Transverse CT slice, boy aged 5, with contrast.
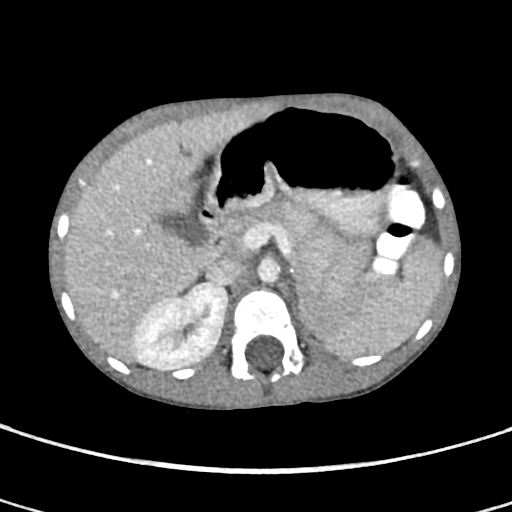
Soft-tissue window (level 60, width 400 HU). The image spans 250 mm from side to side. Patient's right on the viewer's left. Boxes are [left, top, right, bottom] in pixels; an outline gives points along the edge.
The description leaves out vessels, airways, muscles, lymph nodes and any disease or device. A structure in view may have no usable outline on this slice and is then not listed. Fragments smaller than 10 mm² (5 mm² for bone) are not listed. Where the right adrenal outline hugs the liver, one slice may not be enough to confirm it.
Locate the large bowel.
Outline 210,155 212,155 214,159 205,201 196,209 193,210 198,168 202,161; outline 398,170 408,172 415,178 415,188 423,203 425,217 420,232 401,258 398,273 391,277 373,271 370,263 376,254 376,239 386,223 388,195; area 9.5 cm².
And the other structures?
Vertebral canal: [244, 334, 283, 369]
Liver: outline 256,100 280,100 284,103 232,132 201,161 196,171 190,211 156,211 150,216 155,224 186,248 198,250 207,245 212,262 201,269 190,285 158,301 136,321 130,338 135,362 127,364 116,359 84,331 66,289 65,247 72,214 82,192 100,166 138,134 167,122; area 57.1 cm²
Gallbladder: [151, 213, 209, 248]; area 3.2 cm²
Spleen: outline 421,236 434,241 442,253 441,285 422,323 407,339 386,353 344,360 329,352 322,345 324,340 349,325 372,300 402,281 402,260 413,242; area 15.8 cm²
Stomach: outline 290,104 353,112 377,125 391,140 398,164 387,195 385,220 376,235 364,239 348,237 278,190 262,205 224,214 215,211 208,203 216,153 222,143 242,127; area 42.5 cm²
Pancreas: outline 276,199 282,199 285,201 286,209 284,219 281,222 262,221 255,223 250,226 242,235 241,243 244,250 253,256 251,263 247,266 244,266 229,258 225,254 242,228 242,215 240,212 246,210 254,210; area 3.2 cm²
Duodenum: outline 206,203 213,211 220,216 225,216 237,212 241,219 241,224 237,234 229,247 217,259 214,259 210,253 210,230 199,216 201,207; area 3.1 cm²
Small bowel: outline 287,198 303,206 339,234 355,241 371,240 373,251 369,269 400,280 371,299 351,322 322,340 305,327 297,314 290,237 282,225 287,214; area 20.3 cm²
Right kidney: outline 207,282 219,284 227,294 220,334 209,354 193,364 171,370 157,369 140,362 133,354 132,337 142,316 160,302; area 14.3 cm²
Bone: [57, 215, 68, 237]; [62, 293, 74, 319]; [108, 357, 129, 373]; [173, 368, 193, 378]; outline 260,290 275,294 284,303 301,354 301,368 297,373 290,371 284,374 283,344 273,335 260,333 253,337 244,349 247,372 253,377 237,378 232,374 232,338 237,329 234,319 235,311 245,296; [272, 374, 279, 381]; [353, 357, 380, 366]; [416, 320, 431, 339]; [433, 189, 444, 208]; [444, 253, 453, 275]
Body surface (skin): outline 327,92 361,96 390,110 427,151 447,187 461,240 461,269 453,304 437,336 414,361 374,391 323,403 264,406 224,413 203,408 185,409 135,395 105,375 80,350 66,328 54,300 48,273 48,238 54,211 66,181 82,157 117,124 154,106 216,96 319,95